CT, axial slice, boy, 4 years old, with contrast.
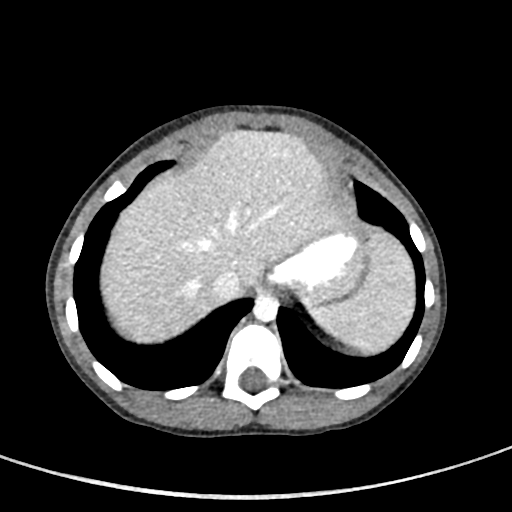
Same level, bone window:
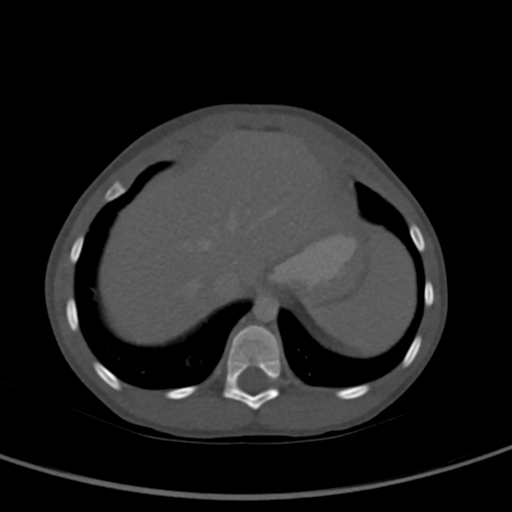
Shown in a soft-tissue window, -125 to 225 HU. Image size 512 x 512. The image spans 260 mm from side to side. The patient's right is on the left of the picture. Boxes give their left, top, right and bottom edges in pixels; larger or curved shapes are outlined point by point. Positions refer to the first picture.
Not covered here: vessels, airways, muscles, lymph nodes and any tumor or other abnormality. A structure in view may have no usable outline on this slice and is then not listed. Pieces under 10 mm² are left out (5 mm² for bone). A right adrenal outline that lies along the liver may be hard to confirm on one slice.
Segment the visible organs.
[{"structure": "spinal canal", "location": ["outline (249, 368) (258, 368) (265, 375) (267, 385) (262, 391) (257, 393) (249, 393) (245, 391) (240, 385) (241, 375) (245, 370)"]},
{"structure": "right lung", "location": ["outline (158, 163) (168, 165) (154, 174) (117, 212) (109, 228) (97, 266) (96, 286) (92, 289) (104, 324) (123, 342) (135, 346) (165, 346) (184, 338) (230, 304) (247, 301) (249, 309) (231, 328) (219, 360) (202, 381) (182, 387) (147, 389) (123, 381) (92, 352) (80, 329) (74, 274) (84, 239) (96, 215) (109, 202) (124, 194) (148, 167)"]},
{"structure": "left lung", "location": ["outline (358, 183) (378, 194) (405, 221) (423, 267) (423, 311) (405, 354) (380, 377) (344, 387) (311, 385) (292, 370) (286, 358) (278, 327) (281, 309) (288, 310) (327, 350) (349, 358) (364, 359) (379, 356) (395, 346) (409, 328) (418, 305) (414, 260) (398, 236) (380, 223) (362, 216) (356, 191)"]},
{"structure": "heart", "location": ["left=338, top=187, right=356, bottom=213"]},
{"structure": "liver", "location": ["outline (235, 130) (296, 134) (304, 139) (328, 170) (337, 197) (357, 219) (359, 226) (327, 231) (292, 249) (265, 272) (263, 282) (256, 288) (245, 289) (234, 270) (220, 272) (212, 284) (213, 306) (167, 338) (138, 342) (125, 337) (110, 321) (100, 289) (102, 262) (120, 216) (156, 177) (176, 168) (187, 168) (217, 138)"]},
{"structure": "spleen", "location": ["outline (377, 230) (394, 237) (410, 260) (414, 306) (403, 331) (391, 344) (379, 351) (362, 352) (322, 330) (308, 309) (313, 305) (341, 300) (359, 286) (368, 267) (366, 240)"]},
{"structure": "stomach", "location": ["outline (341, 230) (357, 232) (365, 244) (367, 254) (365, 271) (352, 292) (339, 299) (317, 304) (295, 291) (278, 290) (267, 285) (266, 274) (285, 256) (322, 235)"]},
{"structure": "skeleton", "location": ["left=66, top=298, right=77, bottom=331", "left=69, top=235, right=83, bottom=263", "left=93, top=362, right=121, bottom=390", "left=104, top=181, right=125, bottom=200", "left=165, top=386, right=196, bottom=399", "outline (249, 325) (262, 326) (267, 329) (275, 336) (280, 347) (280, 370) (275, 380) (271, 380) (256, 365) (249, 365) (238, 376) (238, 387) (252, 396) (271, 387) (277, 389) (279, 393) (277, 396) (264, 402) (257, 409) (223, 395) (232, 339) (240, 330)", "left=336, top=385, right=369, bottom=399", "left=402, top=336, right=421, bottom=367", "left=410, top=223, right=425, bottom=251", "left=425, top=280, right=434, bottom=306"]},
{"structure": "outer skin contour", "location": ["outline (228, 104) (290, 106) (316, 113) (341, 126) (367, 145) (394, 173) (414, 198) (435, 234) (443, 261) (446, 290) (445, 318) (437, 343) (418, 375) (397, 398) (374, 416) (351, 427) (304, 436) (213, 438) (184, 437) (157, 431) (125, 419) (99, 399) (73, 370) (55, 337) (46, 303) (46, 272) (58, 235) (81, 196) (119, 154) (144, 134) (189, 112)"]}]